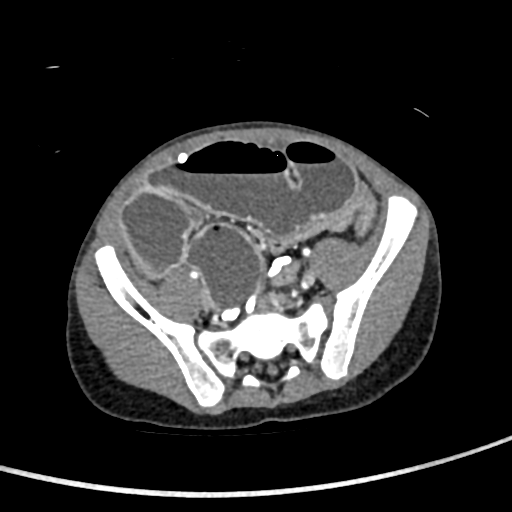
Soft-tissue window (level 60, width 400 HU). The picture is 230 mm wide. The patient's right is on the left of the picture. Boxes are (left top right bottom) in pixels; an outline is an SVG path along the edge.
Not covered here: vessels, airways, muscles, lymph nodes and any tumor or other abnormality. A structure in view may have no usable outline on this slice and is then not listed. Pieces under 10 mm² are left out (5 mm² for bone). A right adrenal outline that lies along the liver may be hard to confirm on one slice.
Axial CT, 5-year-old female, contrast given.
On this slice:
Small intestine: outline M219 139H242L271 146L298 139L311 140L344 155L357 174L355 190L343 207L286 234L269 233L257 223L240 217L216 213L204 215L206 225L226 222L242 229L255 243L265 263L264 278L256 292L224 310L211 307L200 275L192 267L179 265L159 279L143 277L128 253L119 223L123 202L139 188L147 171Z. The large intestine is at outline M360 184H364L369 189L375 201L373 221L366 234L361 237L356 234L354 231L356 219L354 218L340 230H323L293 243L277 255L270 253L268 248L270 241L293 234L342 210L351 201Z; (271 260 299 286). The bones are at outline M106 245L114 249L124 273L154 309L167 319L190 325L194 329L193 343L196 349L224 387L220 399L215 404L203 406L198 402L172 353L114 299L95 257V253Z; outline M313 304L322 307L327 325L320 334L317 350L311 361H307L300 350L290 342L270 358L257 357L247 350H242L236 357L233 374L227 376L218 370L198 344V338L204 331L232 330L255 314L277 313L286 318H296Z; (243 375 259 386); (285 366 299 379); outline M392 196L405 198L415 207L416 214L402 246L368 298L346 374L333 379L326 375L321 361L332 331L337 294L354 284L370 264L384 232L388 200Z. Skin surface: outline M255 121L290 124L346 142L404 180L425 202L435 223L441 270L439 316L425 358L408 378L369 405L314 419L206 431L137 423L101 411L78 385L66 347L68 285L90 225L119 180L155 148L195 130Z.